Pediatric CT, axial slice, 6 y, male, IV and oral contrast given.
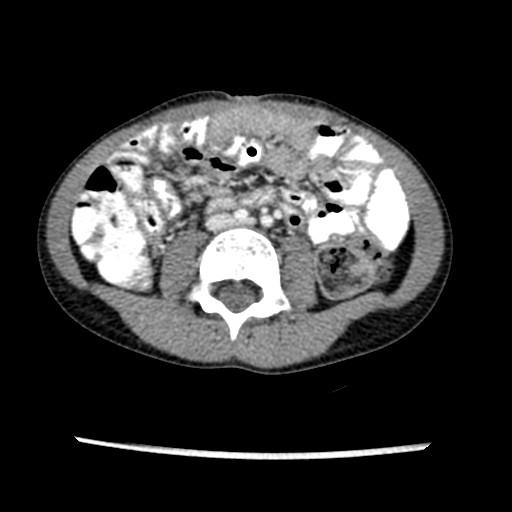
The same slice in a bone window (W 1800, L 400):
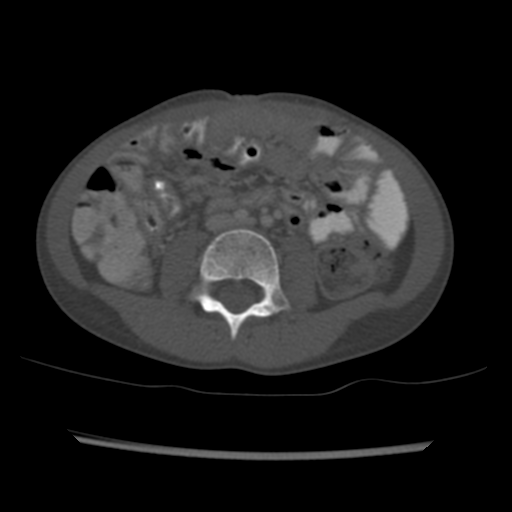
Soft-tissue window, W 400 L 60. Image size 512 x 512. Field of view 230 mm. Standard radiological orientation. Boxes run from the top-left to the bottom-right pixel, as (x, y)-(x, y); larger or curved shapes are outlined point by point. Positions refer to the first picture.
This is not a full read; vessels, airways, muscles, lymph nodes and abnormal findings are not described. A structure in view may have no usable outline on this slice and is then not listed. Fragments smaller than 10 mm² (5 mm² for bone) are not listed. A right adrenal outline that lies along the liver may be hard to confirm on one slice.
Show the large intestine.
Outline (113, 154) (130, 156) (143, 167) (144, 186) (133, 201) (152, 268) (152, 284) (148, 291) (129, 290) (108, 282) (85, 256) (72, 234) (72, 211) (86, 177) (97, 163); outline (366, 232) (378, 239) (390, 257) (392, 270) (389, 279) (348, 297) (325, 297) (320, 291) (313, 268) (316, 251) (326, 244).
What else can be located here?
Small intestine: outline (231, 106) (264, 108) (333, 122) (363, 138) (392, 169) (409, 210) (409, 227) (398, 246) (391, 250) (370, 227) (364, 226) (315, 247) (304, 232) (285, 225) (283, 211) (277, 205) (237, 207) (209, 213) (205, 211) (207, 197) (186, 204) (182, 214) (167, 227) (166, 233) (150, 244) (136, 207) (136, 199) (147, 185) (146, 164) (142, 159) (122, 152) (119, 146) (157, 124)
Bones: outline (237, 228) (261, 234) (270, 243) (277, 256) (279, 285) (289, 308) (266, 317) (248, 317) (232, 339) (224, 318) (217, 312) (205, 311) (191, 295) (202, 282) (200, 263) (206, 248) (222, 232) with a hole (244, 277) (261, 286) (264, 295) (242, 312) (231, 312) (208, 292) (208, 285) (212, 281)
Skin surface: outline (205, 90) (236, 94) (289, 93) (324, 101) (378, 128) (419, 162) (445, 205) (451, 226) (452, 255) (447, 279) (437, 301) (415, 328) (389, 345) (351, 359) (293, 373) (263, 374) (240, 369) (187, 367) (155, 359) (96, 335) (62, 309) (46, 285) (37, 250) (38, 222) (53, 185) (83, 150) (108, 131) (167, 100)